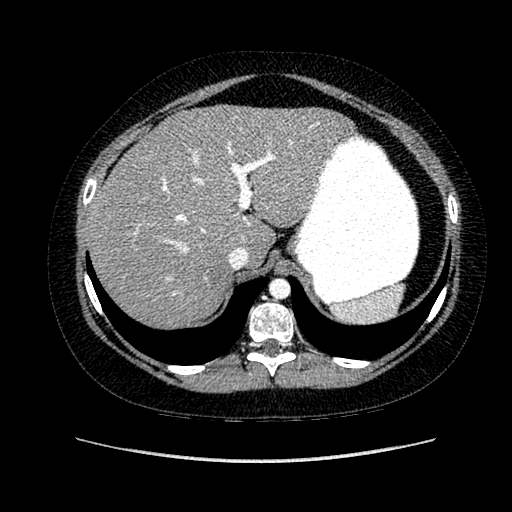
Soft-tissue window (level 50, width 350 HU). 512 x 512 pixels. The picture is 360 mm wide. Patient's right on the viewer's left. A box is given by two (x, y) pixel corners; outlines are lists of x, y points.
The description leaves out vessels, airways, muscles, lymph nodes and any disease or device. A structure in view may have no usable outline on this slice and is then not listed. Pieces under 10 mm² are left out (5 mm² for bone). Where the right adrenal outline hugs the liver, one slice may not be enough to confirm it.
Pediatric CT, axial slice, male aged 13, with intravenous and oral contrast.
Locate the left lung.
Outline (443, 272) (446, 273) (445, 282) (420, 325) (400, 345) (372, 357) (342, 357) (323, 351) (304, 334) (292, 305) (290, 280) (294, 279) (312, 306) (331, 322) (342, 326) (385, 324) (416, 308) (434, 289); about 22.6 cm² on this slice.
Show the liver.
Outline (219, 104) (269, 108) (324, 107) (349, 118) (355, 129) (339, 136) (324, 151) (299, 221) (291, 227) (271, 226) (276, 238) (263, 262) (256, 267) (236, 270) (220, 303) (210, 314) (189, 327) (169, 330) (150, 327) (126, 314) (98, 279) (86, 242) (86, 211) (124, 154) (163, 119) (179, 111); about 189.4 cm² on this slice.
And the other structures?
Spinal canal: (260, 338)-(281, 354)
Right lung: outline (90, 269) (103, 291) (127, 317) (159, 332) (208, 326) (225, 312) (240, 286) (259, 278) (264, 278) (266, 283) (249, 307) (237, 338) (222, 353) (203, 363) (182, 365) (161, 361) (144, 353) (119, 332) (102, 308) (89, 275); about 25.9 cm² on this slice
Spleen: outline (400, 283) (403, 283) (405, 286) (397, 312) (391, 319) (376, 323) (353, 324) (342, 321) (330, 313) (329, 307) (333, 304) (362, 298); about 9.3 cm² on this slice
Stomach: outline (350, 133) (364, 134) (379, 143) (409, 186) (419, 216) (419, 242) (412, 268) (402, 280) (358, 297) (326, 304) (313, 293) (310, 277) (287, 251) (286, 244) (308, 211) (324, 156) (333, 144); about 77.3 cm² on this slice
Skeleton: (84, 180)-(95, 202); outline (86, 277) (90, 280) (93, 290) (99, 302) (99, 311) (94, 306) (88, 294) (85, 282); (170, 366)-(202, 375); outline (253, 352) (261, 354) (267, 358) (274, 358) (280, 354) (290, 352) (294, 355) (294, 357) (289, 361) (280, 363) (275, 368) (274, 372) (271, 373) (267, 367) (261, 362) (253, 361) (248, 358) (249, 354); (250, 304)-(293, 341); (335, 358)-(366, 368); (429, 290)-(445, 319); (448, 197)-(457, 221)
Outer skin contour: outline (236, 50) (315, 52) (362, 64) (408, 93) (440, 128) (463, 163) (479, 199) (485, 224) (487, 263) (483, 291) (475, 320) (460, 352) (438, 378) (414, 395) (372, 411) (322, 419) (217, 421) (175, 417) (115, 397) (96, 383) (71, 353) (52, 307) (47, 256) (54, 207) (72, 163) (103, 123) (147, 82) (189, 60)